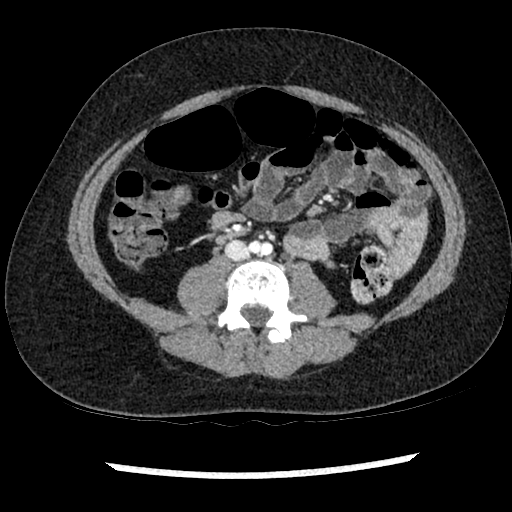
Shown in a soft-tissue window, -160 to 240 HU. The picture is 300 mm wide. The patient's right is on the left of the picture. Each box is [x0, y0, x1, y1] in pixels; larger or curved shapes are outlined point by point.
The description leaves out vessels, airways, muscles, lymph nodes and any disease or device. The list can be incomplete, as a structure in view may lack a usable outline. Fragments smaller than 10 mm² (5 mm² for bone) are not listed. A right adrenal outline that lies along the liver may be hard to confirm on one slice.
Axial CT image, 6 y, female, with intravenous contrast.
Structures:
- Small intestine: outline 220,189 228,191 231,194 232,198 231,204 224,209 215,208 212,206 216,191; outline 326,106 374,126 405,148 416,159 432,188 433,195 427,208 429,228 419,257 414,266 397,279 388,249 374,235 363,234 334,244 330,249 333,269 291,255 283,249 282,236 293,223 354,208 354,199 339,187 325,188 302,212 283,222 260,221 246,215 240,208 250,197 239,184 237,171 240,165 249,159 260,161 273,151 286,150 308,140 316,129 318,108
- Large intestine: outline 126,168 135,168 144,175 161,175 177,184 205,184 214,190 207,206 191,202 181,210 178,218 165,224 169,235 166,253 148,259 140,272 118,259 105,236 113,201 114,178; outline 260,86 275,88 310,102 315,108 312,133 299,143 282,148 244,141 238,159 216,173 173,172 145,159 142,138 152,128 207,104 218,102 228,107 238,95; outline 368,245 379,245 385,249 387,263 393,277 393,286 386,295 363,306 358,304 352,296 349,287 349,275 356,254 362,247
- Bones: outline 253,261 267,262 283,268 289,291 287,308 293,314 306,317 304,321 294,320 290,323 291,334 282,342 273,342 268,337 273,328 266,324 273,311 259,302 245,303 239,310 249,324 248,327 230,330 226,323 221,326 218,324 219,316 227,307 229,279 238,267
- Skin surface: outline 248,27 310,30 367,46 413,73 453,115 487,167 510,219 510,298 497,335 469,369 443,387 414,399 359,413 289,415 241,412 182,418 125,418 96,413 72,403 46,386 28,367 16,343 2,298 10,250 24,211 81,108 121,66 156,46 183,36